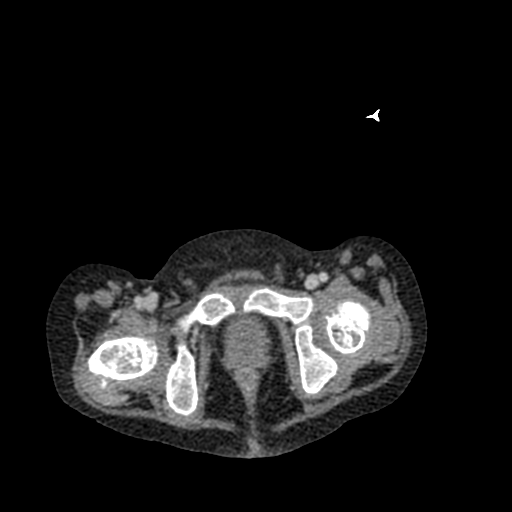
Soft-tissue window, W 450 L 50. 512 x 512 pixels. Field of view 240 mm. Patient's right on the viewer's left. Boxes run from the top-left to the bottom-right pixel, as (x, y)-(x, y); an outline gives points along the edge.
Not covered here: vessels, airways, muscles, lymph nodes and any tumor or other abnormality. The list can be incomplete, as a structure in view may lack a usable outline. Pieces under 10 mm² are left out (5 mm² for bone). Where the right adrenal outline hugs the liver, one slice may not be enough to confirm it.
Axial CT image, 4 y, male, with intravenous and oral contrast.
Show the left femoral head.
At (327, 301)-(369, 353).
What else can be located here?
- Urinary bladder: (223, 319)-(266, 366)
- Rectum: outline (242, 368) (251, 368) (257, 370) (260, 374) (259, 384) (257, 387) (255, 415) (253, 417) (248, 411) (244, 397) (233, 379) (234, 372)
- Right proximal femur: (87, 337)-(157, 379)
- Other bones: (120, 379)-(126, 383); (166, 345)-(197, 415); outline (216, 293) (222, 295) (224, 298) (230, 301) (234, 307) (234, 310) (224, 315) (214, 324) (202, 323) (195, 319) (185, 329) (181, 322) (186, 319) (187, 316) (194, 310) (198, 303) (205, 296); outline (265, 288) (288, 297) (309, 297) (313, 301) (314, 309) (307, 318) (299, 323) (294, 323) (287, 316) (267, 315) (256, 309) (249, 311) (244, 310) (244, 303) (250, 295) (256, 290); outline (303, 325) (308, 325) (311, 328) (311, 343) (328, 355) (337, 366) (334, 375) (330, 377) (315, 393) (308, 393) (303, 388) (301, 381) (300, 361) (296, 345) (296, 330)
- Skin surface: outline (231, 229) (261, 230) (315, 249) (357, 236) (378, 238) (396, 249) (413, 272) (426, 318) (423, 354) (404, 390) (384, 407) (353, 419) (315, 441) (285, 453) (258, 458) (207, 454) (125, 435) (83, 415) (65, 402) (54, 383) (46, 340) (48, 310) (62, 281) (77, 268) (89, 264) (105, 264) (147, 275) (190, 240)